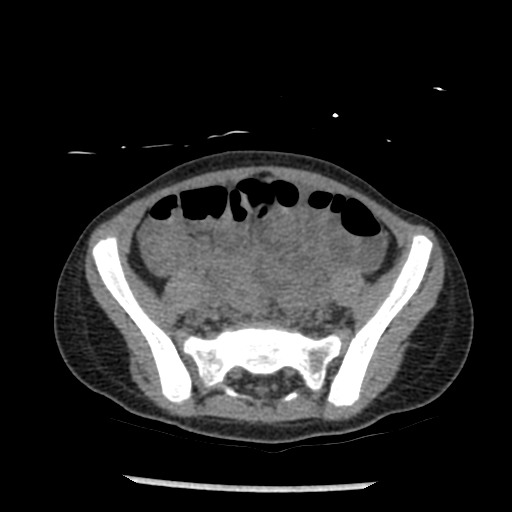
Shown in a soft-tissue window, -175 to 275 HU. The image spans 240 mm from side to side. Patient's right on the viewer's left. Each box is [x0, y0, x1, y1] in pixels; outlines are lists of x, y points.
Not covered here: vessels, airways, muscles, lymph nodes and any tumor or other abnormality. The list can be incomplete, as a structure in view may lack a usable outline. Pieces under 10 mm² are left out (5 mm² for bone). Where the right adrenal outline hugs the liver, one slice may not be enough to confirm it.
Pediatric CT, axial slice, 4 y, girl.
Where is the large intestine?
Outline 245,275 252,277 265,294 269,305 269,311 265,315 247,315 238,311 226,301 225,296 231,284 236,279.
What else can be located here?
Small intestine: outline 251,175 290,179 363,201 381,222 387,235 387,246 379,265 369,274 348,266 337,269 327,285 328,305 306,316 287,313 250,272 241,271 221,285 196,264 180,265 163,277 147,267 138,244 138,227 155,200 177,190
Skeleton: outline 109,237 116,241 123,275 134,299 149,319 170,339 189,375 189,396 179,402 170,400 162,392 158,369 148,341 107,288 100,275 93,249 101,240; outline 247,328 298,333 312,340 336,336 340,342 339,352 325,364 323,379 317,389 310,387 300,371 290,365 267,373 255,373 235,365 224,374 221,381 209,385 200,375 194,358 184,351 184,343 190,337 213,340 226,331; [226, 389, 236, 395]; [286, 393, 296, 400]; outline 418,235 424,236 431,242 422,278 415,291 380,335 368,362 357,399 350,405 336,405 328,398 349,345 390,294 408,258 413,239
Outer skin contour: outline 226,150 273,150 325,160 360,178 395,204 428,220 441,231 453,249 467,283 473,312 473,333 463,366 438,397 420,407 343,435 290,443 250,443 200,435 135,415 87,387 68,368 54,333 54,301 62,269 80,235 101,212 158,176 195,158